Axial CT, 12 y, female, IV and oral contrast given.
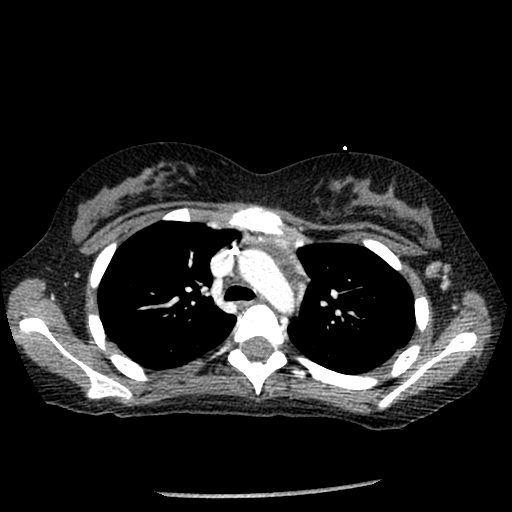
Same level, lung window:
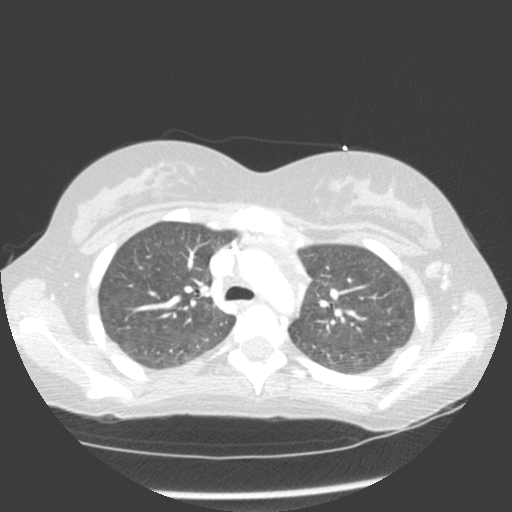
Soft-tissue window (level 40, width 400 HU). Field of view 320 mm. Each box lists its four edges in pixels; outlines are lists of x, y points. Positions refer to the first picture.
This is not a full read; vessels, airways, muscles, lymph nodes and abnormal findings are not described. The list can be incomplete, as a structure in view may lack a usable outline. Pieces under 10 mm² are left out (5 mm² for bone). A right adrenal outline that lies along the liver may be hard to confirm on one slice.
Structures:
The right breast is at outline (163, 160) (193, 164) (197, 170) (197, 178) (193, 185) (172, 198) (145, 201) (124, 207) (94, 225) (78, 244) (72, 241) (74, 213) (84, 198) (112, 182). Right lung: outline (158, 222) (202, 224) (211, 230) (232, 230) (236, 234) (209, 259) (210, 284) (194, 280) (199, 295) (211, 299) (215, 307) (234, 316) (235, 322) (225, 337) (210, 349) (178, 365) (159, 369) (135, 360) (108, 335) (98, 304) (100, 284) (117, 250) (129, 238) with a hole (191, 249) (194, 263) (189, 269) (187, 258) with a hole (186, 285) (194, 289) (189, 294) (183, 290) with a hole (174, 295) (179, 295) (180, 300) (171, 308) (135, 309) (140, 305) (162, 303). Esophagus: left=237, top=301, right=253, bottom=309. Spinal canal at left=242, top=336, right=273, bottom=363. Thymus: outline (247, 238) (270, 239) (281, 244) (292, 253) (299, 268) (299, 281) (296, 289) (292, 286) (273, 256) (268, 251) (248, 249) (242, 245) (242, 241). Left lung at outline (316, 244) (364, 248) (396, 272) (409, 288) (413, 301) (411, 334) (405, 343) (369, 369) (353, 373) (332, 369) (310, 358) (290, 338) (288, 327) (300, 315) (304, 296) (312, 281) (299, 251) with a hole (331, 287) (350, 291) (333, 300) (329, 295) with a hole (320, 299) (325, 299) (329, 305) (322, 308) (318, 303) with a hole (336, 307) (353, 309) (365, 319) (358, 320) (344, 312) (345, 321) (341, 322) (333, 315). Left breast: outline (345, 176) (368, 178) (368, 186) (375, 192) (379, 192) (388, 182) (393, 181) (408, 199) (427, 203) (431, 209) (434, 227) (443, 240) (441, 248) (437, 251) (427, 249) (421, 246) (407, 229) (366, 213) (355, 211) (340, 217) (324, 215) (316, 203) (319, 189) (326, 182). Bones at outline (31, 317) (39, 318) (45, 324) (54, 339) (70, 355) (94, 371) (112, 379) (125, 387) (131, 395) (128, 398) (121, 395) (90, 397) (88, 394) (91, 388) (90, 378) (78, 364) (63, 354) (52, 341) (42, 333) (36, 331) (25, 332) (20, 329) (19, 323) (23, 319); left=89, top=315, right=105, bottom=349; outline (112, 244) (115, 244) (115, 249) (98, 283) (93, 287) (90, 283) (90, 276) (94, 264) (98, 256) (104, 249); outline (115, 354) (127, 358) (139, 366) (146, 378) (142, 381) (135, 380) (120, 371) (111, 359) (111, 356); left=164, top=209, right=189, bottom=220; outline (235, 349) (238, 349) (251, 363) (260, 362) (264, 364) (276, 350) (284, 355) (286, 362) (281, 367) (275, 369) (266, 377) (261, 385) (259, 393) (256, 393) (254, 385) (246, 375) (232, 365) (228, 360) (228, 356); left=230, top=208, right=282, bottom=234; left=234, top=304, right=284, bottom=347; outline (299, 358) (304, 358) (319, 366) (339, 374) (369, 377) (374, 379) (376, 382) (365, 389) (348, 389) (327, 382) (323, 382) (313, 377) (308, 368) (299, 360); outline (365, 240) (374, 240) (384, 245) (397, 258) (401, 266) (400, 268) (396, 269) (382, 257) (367, 247) (364, 244); outline (464, 332) (473, 333) (476, 336) (475, 343) (468, 350) (452, 352) (436, 361) (414, 382) (402, 390) (387, 405) (380, 406) (380, 402) (387, 395) (409, 379) (426, 362) (441, 353) (458, 334); outline (412, 346) (419, 347) (415, 360) (402, 373) (395, 376) (392, 375) (393, 365) (400, 354); left=415, top=297, right=428, bottom=330. Skin surface at outline (152, 142) (201, 146) (255, 172) (269, 172) (322, 154) (352, 151) (390, 158) (418, 173) (449, 204) (503, 299) (501, 326) (477, 382) (454, 402) (393, 430) (368, 429) (329, 417) (198, 413) (138, 417) (93, 415) (48, 401) (32, 379) (14, 339) (1, 297) (1, 273) (41, 239) (64, 194) (84, 171) (114, 152).